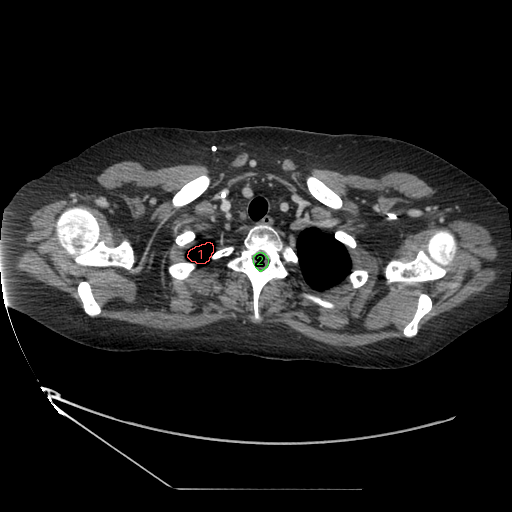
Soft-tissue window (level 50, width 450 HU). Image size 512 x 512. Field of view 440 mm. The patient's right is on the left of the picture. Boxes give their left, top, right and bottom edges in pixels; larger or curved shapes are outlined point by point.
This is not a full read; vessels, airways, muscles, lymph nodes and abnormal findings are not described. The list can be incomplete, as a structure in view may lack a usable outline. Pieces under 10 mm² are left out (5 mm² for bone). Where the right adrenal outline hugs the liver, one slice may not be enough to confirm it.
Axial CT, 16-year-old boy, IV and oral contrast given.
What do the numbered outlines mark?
1: right lung
2: spinal canal
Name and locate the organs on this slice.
Spinal canal: outline (258, 252) (264, 253) (268, 258) (267, 266) (261, 271) (258, 270) (253, 263) (253, 256). Right lung at outline (206, 242) (210, 242) (213, 245) (213, 252) (209, 260) (205, 263) (196, 263) (194, 261) (191, 261) (187, 257) (188, 251) (195, 246) (204, 244). The left lung is at outline (309, 228) (315, 228) (341, 243) (351, 263) (349, 270) (342, 279) (324, 289) (315, 289) (307, 282) (298, 257) (298, 239). The esophagus is at left=260, top=216, right=271, bottom=224. The skeleton is at outline (73, 208) (85, 209) (96, 219) (100, 234) (98, 242) (104, 240) (108, 247) (117, 247) (124, 241) (128, 243) (132, 249) (134, 260) (129, 269) (119, 265) (79, 264) (58, 243) (55, 235) (57, 222) (64, 212); outline (83, 281) (87, 282) (90, 286) (94, 299) (100, 308) (100, 312) (98, 314) (90, 315) (85, 311) (83, 307) (83, 302) (77, 292) (77, 288) (80, 282); outline (180, 262) (189, 263) (193, 266) (193, 268) (184, 279) (177, 280) (170, 273) (169, 269) (174, 264); outline (201, 175) (206, 176) (209, 180) (205, 190) (190, 202) (181, 206) (175, 206) (172, 201) (173, 197) (185, 184); outline (185, 231) (193, 232) (194, 238) (186, 244) (179, 246) (175, 240) (179, 235); outline (227, 247) (233, 248) (228, 255) (222, 255) (215, 259) (212, 257) (218, 250); outline (258, 225) (268, 226) (277, 233) (281, 243) (281, 249) (277, 253) (287, 273) (282, 278) (273, 278) (264, 284) (259, 293) (258, 317) (256, 318) (254, 316) (253, 288) (250, 279) (242, 271) (236, 271) (229, 267) (228, 264) (236, 258) (239, 258) (242, 252) (247, 249) (243, 244) (244, 241) (250, 230) with a hole (259, 251) (265, 252) (270, 258) (268, 267) (263, 271) (259, 271) (252, 261) (252, 257); outline (287, 247) (291, 248) (294, 252) (297, 258) (295, 262) (287, 261) (284, 258) (283, 252) (284, 249); outline (310, 177) (316, 177) (332, 191) (335, 192) (342, 201) (341, 206) (338, 208) (332, 208) (315, 198) (311, 194) (307, 184) (307, 181); left=313, top=298, right=331, bottom=307; outline (337, 231) (342, 231) (351, 236) (356, 244) (355, 247) (353, 248) (337, 239) (335, 237) (335, 233); outline (355, 270) (363, 270) (367, 273) (366, 281) (356, 288) (353, 286) (350, 278) (351, 274); outline (440, 231) (447, 232) (455, 243) (455, 252) (450, 262) (445, 265) (438, 264) (442, 268) (447, 269) (442, 277) (413, 283) (388, 281) (385, 270) (390, 262) (411, 261) (420, 250) (429, 257) (430, 253) (427, 249) (427, 245) (436, 232); outline (421, 294) (425, 294) (429, 297) (432, 302) (432, 308) (419, 320) (417, 331) (415, 334) (407, 336) (404, 334) (403, 329) (412, 320) (413, 315) (417, 309) (418, 299). Outer skin contour at outline (250, 126) (393, 138) (439, 156) (480, 182) (504, 206) (509, 216) (510, 289) (503, 308) (417, 363) (394, 369) (368, 369) (323, 361) (269, 359) (236, 353) (157, 349) (109, 351) (73, 341) (6, 306) (0, 283) (1, 219) (10, 200) (25, 184) (121, 132) (159, 127) (227, 130).